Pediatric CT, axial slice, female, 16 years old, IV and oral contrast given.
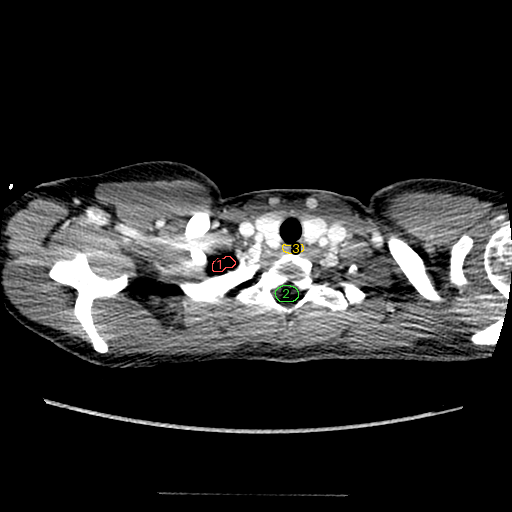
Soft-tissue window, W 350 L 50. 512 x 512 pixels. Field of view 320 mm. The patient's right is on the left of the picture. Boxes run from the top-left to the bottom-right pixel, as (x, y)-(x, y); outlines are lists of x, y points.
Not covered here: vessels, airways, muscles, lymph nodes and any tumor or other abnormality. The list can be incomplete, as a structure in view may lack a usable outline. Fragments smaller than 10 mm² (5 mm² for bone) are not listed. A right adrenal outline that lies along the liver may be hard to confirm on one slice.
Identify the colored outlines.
1: right lung
2: spinal canal
3: esophagus
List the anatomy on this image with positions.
| Label | Position |
|---|---|
| Right lung | outline (225, 256) (230, 256) (235, 261) (235, 264) (232, 267) (226, 267) (222, 271) (213, 271) (213, 261) (217, 258) (223, 258) |
| Spinal canal | outline (282, 285) (290, 285) (295, 287) (298, 291) (298, 297) (293, 301) (279, 301) (274, 293) (275, 290) |
| Esophagus | (282, 244)-(303, 253) |
| Bones | outline (78, 253) (85, 255) (90, 269) (98, 277) (107, 280) (113, 280) (123, 275) (127, 277) (126, 284) (116, 293) (110, 296) (98, 296) (92, 300) (90, 308) (92, 322) (98, 335) (107, 346) (107, 350) (104, 352) (94, 348) (90, 337) (74, 313) (75, 303) (79, 294) (78, 290) (71, 285) (56, 281) (49, 274) (57, 262) (71, 261); outline (257, 264) (258, 267) (251, 277) (231, 287) (221, 296) (218, 295) (216, 297) (217, 301) (215, 302) (196, 301) (191, 298) (181, 286) (182, 284) (187, 283) (199, 284) (207, 279) (221, 276) (229, 272) (249, 270); outline (195, 212) (202, 212) (208, 215) (210, 226) (202, 236) (196, 233) (187, 235) (185, 234) (187, 223); outline (285, 254) (299, 254) (301, 258) (308, 260) (311, 264) (308, 273) (311, 284) (313, 286) (325, 286) (341, 293) (347, 303) (346, 307) (344, 309) (332, 310) (319, 307) (311, 300) (296, 307) (309, 288) (301, 288) (295, 283) (305, 277) (305, 272) (291, 260) (280, 263) (280, 267) (276, 268) (277, 273) (286, 279) (269, 291) (276, 303) (290, 311) (279, 311) (275, 308) (265, 309) (264, 305) (244, 303) (238, 299) (237, 296) (242, 290) (255, 285) (262, 275); outline (343, 284) (351, 284) (356, 287) (364, 294) (362, 299) (358, 302) (351, 303) (346, 297) (346, 287); (349, 265)-(355, 271); outline (392, 238) (402, 241) (418, 255) (423, 264) (425, 274) (439, 299) (432, 300) (423, 296) (409, 280) (390, 251) (389, 242); outline (465, 235) (471, 239) (472, 243) (471, 247) (463, 259) (461, 267) (466, 282) (461, 285) (458, 285) (451, 279) (451, 252) (454, 245); outline (498, 318) (501, 318) (502, 321) (498, 329) (496, 341) (490, 344) (475, 343) (472, 337) (479, 331) (484, 330) (497, 322); outline (507, 223) (509, 227) (509, 238) (511, 246) (511, 266) (509, 273) (509, 288) (506, 297) (488, 278) (488, 273) (485, 269) (484, 254) (486, 252) (486, 246) (490, 237) (504, 226) (507, 226) |
| Skin surface | outline (147, 161) (171, 161) (191, 166) (230, 195) (274, 188) (310, 188) (365, 199) (389, 184) (413, 178) (455, 180) (497, 192) (510, 213) (511, 282) (510, 299) (494, 347) (485, 357) (469, 361) (331, 359) (289, 363) (223, 359) (129, 369) (95, 365) (66, 352) (23, 325) (1, 297) (1, 216) (17, 198) (45, 182) (98, 174) |